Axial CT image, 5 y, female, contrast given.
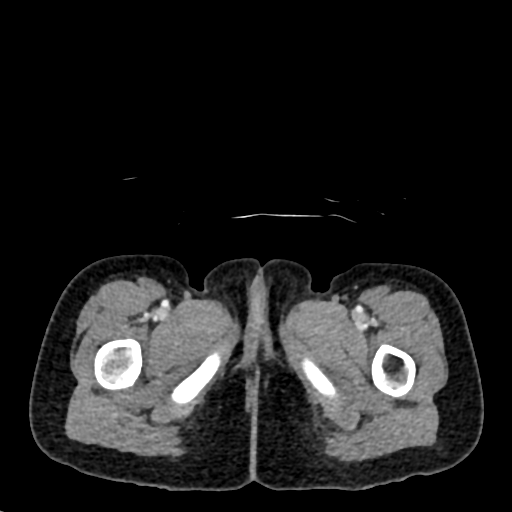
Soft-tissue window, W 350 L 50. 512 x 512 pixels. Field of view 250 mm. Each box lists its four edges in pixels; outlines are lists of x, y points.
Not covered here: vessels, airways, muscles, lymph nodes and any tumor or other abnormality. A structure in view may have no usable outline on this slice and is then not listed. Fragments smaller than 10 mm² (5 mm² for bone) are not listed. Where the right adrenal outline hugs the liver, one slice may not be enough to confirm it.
On this slice:
Right proximal femur at left=95, top=339, right=141, bottom=389. Left proximal femur: left=372, top=345, right=414, bottom=396. Other bones: outline (214, 354) (218, 356) (219, 363) (209, 380) (189, 401) (180, 403) (174, 400) (172, 397) (174, 390) (185, 379) (190, 376) (209, 356); outline (306, 360) (311, 362) (331, 384) (334, 390) (334, 393) (332, 395) (321, 392) (310, 380) (304, 368) (304, 362). Skin surface: outline (127, 254) (165, 256) (196, 277) (224, 262) (240, 258) (290, 260) (301, 265) (321, 283) (366, 263) (407, 264) (435, 274) (452, 290) (461, 306) (477, 360) (483, 394) (483, 422) (476, 444) (466, 457) (444, 471) (356, 491) (280, 491) (260, 486) (219, 492) (169, 491) (97, 478) (55, 461) (37, 444) (29, 418) (32, 378) (46, 327) (58, 299) (74, 276) (98, 260).